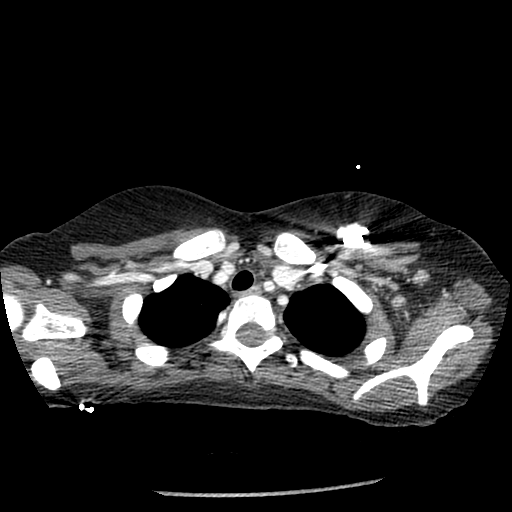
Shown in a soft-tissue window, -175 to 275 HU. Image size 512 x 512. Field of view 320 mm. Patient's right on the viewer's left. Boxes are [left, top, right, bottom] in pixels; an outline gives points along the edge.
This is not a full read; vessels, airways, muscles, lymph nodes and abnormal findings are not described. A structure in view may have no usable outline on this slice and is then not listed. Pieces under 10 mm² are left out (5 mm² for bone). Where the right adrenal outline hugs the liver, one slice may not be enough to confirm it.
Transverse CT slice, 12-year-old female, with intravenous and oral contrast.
Anatomy:
- Right lung: outline 185,274 216,286 229,300 217,312 215,322 207,334 184,345 163,345 144,332 140,314 148,297 160,294
- Spinal canal: [235, 322, 268, 346]
- Esophagus: [239, 285, 261, 296]
- Left lung: outline 318,285 331,286 342,294 363,321 360,340 345,353 330,355 311,349 290,330 284,319 290,299 298,292
- Skeleton: [4, 295, 23, 328]; [22, 304, 85, 341]; [31, 357, 60, 389]; [122, 293, 142, 324]; [136, 344, 167, 366]; [153, 277, 173, 291]; [174, 231, 224, 261]; outline 250,295 257,295 269,302 274,315 274,328 273,330 265,330 255,321 247,321 236,330 235,338 250,348 261,345 273,335 282,341 281,347 261,359 253,371 248,368 239,356 211,345 223,337 222,331 228,323 228,318 234,304 241,297; [274, 233, 315, 264]; outline 303,350 311,352 333,364 340,366 346,370 347,374 343,377 335,377 321,370 313,368 302,360 301,352; outline 336,276 344,277 355,283 369,297 372,303 372,308 368,312 365,312 361,311 356,307 346,295 333,284 332,281; outline 454,325 469,327 473,335 466,342 456,344 443,354 440,362 430,374 427,386 427,400 424,404 418,402 418,389 416,384 407,375 396,376 382,381 362,393 357,399 354,399 354,394 368,380 394,369 410,366 421,359 436,338 445,329; [364, 337, 386, 364]
- Outer skin contour: outline 146,185 182,188 245,212 336,191 368,192 403,202 463,232 483,249 510,285 510,296 495,344 473,389 460,405 440,419 410,427 384,427 343,415 296,409 241,409 196,403 113,403 90,407 50,403 36,386 22,359 1,301 1,248 27,234 55,228 113,194